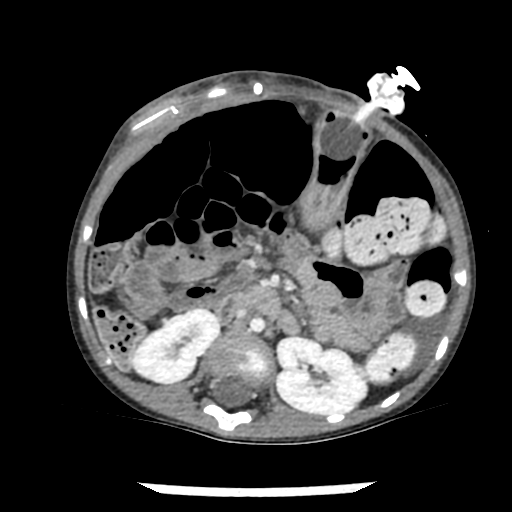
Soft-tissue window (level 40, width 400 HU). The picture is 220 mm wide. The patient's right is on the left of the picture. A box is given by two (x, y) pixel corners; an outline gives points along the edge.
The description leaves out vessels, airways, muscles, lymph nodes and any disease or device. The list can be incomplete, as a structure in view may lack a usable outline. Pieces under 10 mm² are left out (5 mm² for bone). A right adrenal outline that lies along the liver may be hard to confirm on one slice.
Axial CT, female aged 4, contrast-enhanced.
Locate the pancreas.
At (246, 283)-(260, 288).
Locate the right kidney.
Outline (195, 309) (204, 309) (213, 313) (219, 322) (219, 333) (205, 352) (197, 357) (192, 371) (184, 378) (167, 384) (139, 374) (134, 369) (133, 356) (145, 337) (158, 330) (173, 316).
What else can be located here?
Spinal canal: outline (229, 375) (239, 376) (249, 382) (253, 387) (249, 400) (242, 405) (234, 407) (225, 406) (218, 403) (214, 397) (214, 390) (219, 380)
Stomach: outline (328, 109) (336, 109) (360, 118) (369, 128) (369, 137) (349, 178) (341, 204) (322, 227) (313, 228) (304, 220) (303, 201) (316, 168) (318, 127)
Duodenum: outline (262, 288) (271, 288) (278, 296) (281, 310) (275, 317) (270, 318) (260, 312) (253, 305) (246, 305) (237, 311) (228, 323) (220, 322) (218, 315) (213, 310) (213, 308) (221, 297) (242, 290)
Small intestine: outline (209, 167) (232, 176) (246, 192) (265, 198) (283, 210) (292, 210) (295, 228) (317, 244) (323, 255) (331, 260) (376, 271) (406, 259) (408, 263) (401, 281) (406, 322) (383, 334) (364, 355) (340, 347) (326, 347) (306, 335) (280, 334) (273, 321) (284, 308) (304, 325) (309, 324) (295, 281) (276, 269) (221, 295) (210, 308) (191, 307) (181, 313) (167, 309) (145, 321) (138, 319) (122, 303) (117, 289) (127, 267) (141, 252) (142, 233) (152, 224) (169, 218) (182, 193) (199, 183)
Large intestine: outline (255, 98) (290, 100) (314, 123) (314, 167) (298, 203) (288, 209) (282, 208) (258, 193) (247, 191) (227, 171) (209, 165) (199, 181) (181, 192) (168, 217) (157, 219) (141, 230) (139, 252) (115, 285) (101, 293) (91, 293) (87, 263) (92, 233) (100, 208) (120, 175) (180, 122) (216, 106); outline (98, 305) (106, 305) (112, 310) (117, 308) (124, 309) (149, 330) (135, 347) (131, 355) (130, 369) (126, 373) (122, 373) (115, 366) (98, 337) (91, 311) (93, 306); outline (377, 136) (390, 136) (407, 148) (427, 170) (439, 194) (451, 244) (452, 290) (446, 305) (429, 317) (415, 317) (406, 309) (403, 281) (410, 264) (407, 257) (384, 267) (364, 269) (326, 256) (320, 243) (323, 229) (344, 202) (352, 176) (368, 144); outline (401, 326) (409, 326) (416, 332) (419, 341) (417, 358) (411, 369) (397, 381) (389, 385) (374, 385) (366, 376) (364, 359) (370, 349) (381, 338)
Left kidney: outline (289, 336) (307, 338) (323, 350) (340, 350) (354, 358) (368, 385) (364, 398) (351, 411) (330, 415) (300, 411) (286, 403) (278, 394) (275, 384) (282, 369) (276, 347)
Bones: (79, 298)-(86, 317); (84, 226)-(91, 239); outline (210, 404) (219, 407) (228, 414) (247, 412) (251, 419) (246, 423) (239, 423) (231, 430) (222, 429) (219, 426) (218, 421) (212, 415) (204, 411) (204, 408); (247, 352)-(264, 371); (327, 414)-(343, 422); (381, 393)-(398, 407); (436, 337)-(447, 359); (455, 270)-(466, 285)
Skin surface: outline (234, 71) (291, 74) (356, 94) (383, 109) (396, 122) (409, 125) (442, 164) (457, 188) (469, 224) (474, 253) (474, 296) (469, 319) (453, 357) (434, 385) (415, 404) (383, 424) (351, 435) (299, 444) (258, 445) (213, 439) (155, 421) (124, 403) (94, 374) (76, 342) (66, 291) (69, 245) (86, 193) (111, 141) (136, 111) (155, 98) (184, 84)